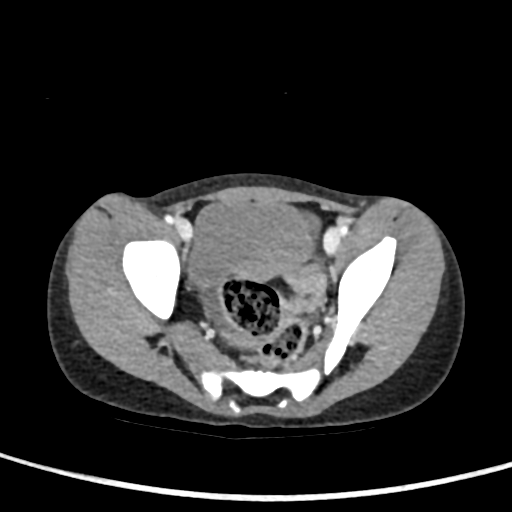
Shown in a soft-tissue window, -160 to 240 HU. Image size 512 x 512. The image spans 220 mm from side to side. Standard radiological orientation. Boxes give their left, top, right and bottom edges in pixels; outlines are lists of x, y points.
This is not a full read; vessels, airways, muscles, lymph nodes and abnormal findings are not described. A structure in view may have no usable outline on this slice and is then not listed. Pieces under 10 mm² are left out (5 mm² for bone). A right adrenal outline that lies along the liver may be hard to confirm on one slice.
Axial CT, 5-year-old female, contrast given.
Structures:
Small intestine at outline (249, 262) (301, 262) (301, 264) (268, 280) (241, 275) (234, 272) (237, 268); left=300, top=208, right=322, bottom=248. Large intestine at outline (313, 262) (325, 269) (327, 301) (305, 319) (308, 334) (303, 350) (287, 363) (267, 365) (258, 355) (256, 342) (240, 332) (225, 316) (218, 292) (220, 283) (234, 276) (253, 278) (270, 284) (287, 299) (292, 288) (283, 280) (283, 275). Urinary bladder: outline (238, 201) (275, 202) (296, 208) (309, 231) (311, 255) (292, 261) (247, 261) (211, 283) (193, 283) (187, 267) (198, 212) (210, 203). Bones at outline (155, 240) (171, 244) (179, 262) (179, 277) (174, 303) (167, 318) (157, 316) (136, 297) (123, 269) (123, 254) (127, 244) (133, 241); outline (312, 369) (317, 370) (319, 378) (311, 392) (301, 400) (297, 400) (293, 396) (292, 391) (286, 386) (277, 387) (264, 395) (253, 395) (244, 391) (225, 375) (220, 377) (221, 390) (219, 395) (214, 398) (202, 382) (202, 375) (210, 372) (221, 374) (250, 370) (254, 372) (261, 371) (287, 374); left=230, top=402, right=239, bottom=412; outline (386, 236) (396, 241) (390, 275) (381, 293) (351, 335) (341, 357) (327, 374) (324, 371) (325, 354) (334, 336) (337, 323) (338, 291) (342, 276) (354, 260). Skin surface at outline (231, 173) (277, 174) (346, 192) (390, 196) (417, 207) (439, 227) (459, 266) (464, 292) (464, 323) (451, 368) (430, 396) (405, 412) (366, 423) (313, 429) (255, 430) (205, 426) (131, 413) (89, 397) (70, 382) (54, 355) (46, 313) (52, 262) (68, 229) (102, 197) (151, 194) (194, 180).